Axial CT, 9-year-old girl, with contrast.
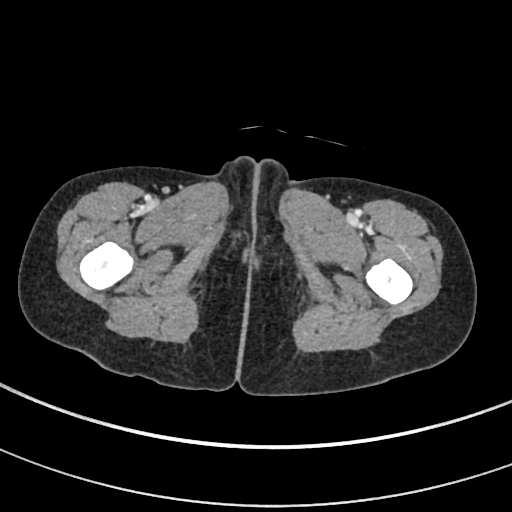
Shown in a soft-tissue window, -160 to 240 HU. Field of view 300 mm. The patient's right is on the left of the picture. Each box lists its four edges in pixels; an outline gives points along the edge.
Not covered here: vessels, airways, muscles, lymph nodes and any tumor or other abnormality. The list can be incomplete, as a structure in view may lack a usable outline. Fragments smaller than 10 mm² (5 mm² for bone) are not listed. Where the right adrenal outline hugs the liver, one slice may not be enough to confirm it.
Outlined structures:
Right proximal femur: outline (109, 241) (121, 247) (131, 257) (133, 266) (128, 273) (115, 282) (98, 289) (92, 287) (85, 281) (80, 273) (80, 263) (91, 251)
Left proximal femur: outline (387, 258) (394, 261) (410, 276) (412, 280) (411, 291) (405, 299) (397, 303) (392, 303) (385, 300) (370, 287) (366, 280) (367, 272) (373, 266) (381, 263)
Outer skin contour: outline (239, 157) (273, 160) (297, 178) (337, 176) (367, 180) (420, 194) (442, 207) (459, 228) (475, 273) (475, 314) (471, 329) (460, 347) (430, 369) (372, 387) (325, 395) (259, 397) (238, 389) (175, 389) (145, 379) (118, 375) (49, 341) (30, 325) (18, 294) (20, 261) (34, 222) (62, 185) (82, 174) (123, 166) (155, 166) (209, 173)